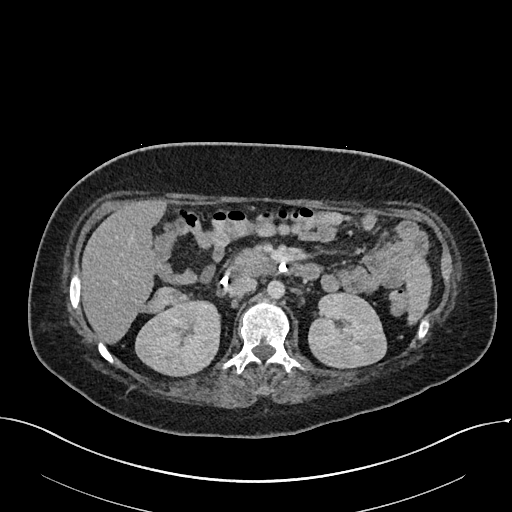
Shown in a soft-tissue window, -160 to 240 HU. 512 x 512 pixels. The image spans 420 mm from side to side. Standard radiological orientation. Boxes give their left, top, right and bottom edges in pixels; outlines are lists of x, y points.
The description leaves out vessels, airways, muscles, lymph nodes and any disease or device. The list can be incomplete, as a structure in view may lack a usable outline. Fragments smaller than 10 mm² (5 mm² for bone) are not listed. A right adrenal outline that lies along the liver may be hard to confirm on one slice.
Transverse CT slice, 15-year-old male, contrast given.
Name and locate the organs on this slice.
Liver: outline (146, 203) (166, 206) (150, 229) (153, 258) (151, 288) (124, 334) (114, 343) (108, 343) (95, 331) (84, 309) (84, 250) (108, 217) (126, 206); about 52.8 cm² on this slice. Right kidney: outline (193, 300) (211, 302) (217, 309) (220, 327) (215, 356) (202, 370) (189, 375) (172, 376) (152, 369) (135, 352) (139, 331) (157, 314); about 34.1 cm² on this slice. Large intestine at outline (162, 287) (180, 288) (190, 292) (193, 295) (189, 299) (175, 303) (155, 313) (140, 313) (143, 306) (152, 298) (156, 291); left=211, top=209, right=247, bottom=229; left=256, top=207, right=352, bottom=224; left=389, top=288, right=408, bottom=317; about 19.7 cm² on this slice. The small intestine is at outline (179, 207) (187, 211) (196, 211) (203, 231) (223, 231) (231, 225) (246, 222) (262, 224) (276, 220) (296, 224) (318, 221) (337, 226) (338, 229) (335, 237) (329, 242) (301, 240) (295, 233) (271, 237) (245, 235) (225, 246) (219, 262) (211, 256) (214, 246) (207, 249) (199, 247) (193, 233) (188, 231) (177, 236) (166, 261) (175, 274) (181, 274) (189, 267) (198, 276) (209, 264) (215, 265) (214, 274) (209, 283) (197, 281) (185, 286) (171, 285) (155, 274) (152, 233) (163, 234) (163, 224) (176, 218) (173, 211); left=301, top=262, right=324, bottom=280; outline (404, 220) (415, 222) (427, 233) (429, 255) (426, 257) (417, 249) (412, 251) (405, 265) (404, 279) (400, 286) (384, 287) (380, 285) (372, 293) (359, 294) (348, 292) (341, 286) (335, 291) (326, 291) (323, 288) (320, 280) (323, 275) (339, 270) (353, 270) (388, 242) (400, 242) (402, 238) (394, 228); left=360, top=213, right=376, bottom=231; about 58.9 cm² on this slice. Duodenum: outline (229, 268) (237, 268) (245, 273) (232, 281) (229, 289) (223, 297) (218, 297) (216, 295) (216, 288) (222, 275); left=266, top=261, right=302, bottom=275; about 5.9 cm² on this slice. The pancreas is at left=232, top=249, right=273, bottom=276; about 4.9 cm² on this slice. Spinal canal: left=252, top=345, right=275, bottom=359. The left kidney is at outline (334, 292) (359, 296) (372, 307) (387, 343) (385, 355) (379, 361) (342, 369) (322, 363) (312, 353) (308, 344) (309, 329) (313, 321) (324, 316) (318, 302) (322, 296); about 31.9 cm² on this slice. The spleen is at left=405, top=251, right=431, bottom=326; about 10.0 cm² on this slice. The skeleton is at left=70, top=277, right=80, bottom=307; left=99, top=344, right=112, bottom=361; outline (262, 303) (275, 306) (284, 314) (288, 329) (283, 340) (283, 347) (287, 355) (299, 365) (294, 365) (287, 371) (282, 363) (269, 362) (268, 360) (275, 353) (276, 349) (269, 343) (268, 336) (262, 332) (258, 342) (251, 349) (251, 352) (259, 361) (249, 361) (238, 373) (235, 364) (233, 363) (225, 367) (224, 365) (236, 356) (244, 346) (241, 329) (244, 324) (242, 320) (245, 313) (252, 307); left=419, top=322, right=427, bottom=336. The outer skin contour is at outline (173, 142) (256, 142) (342, 148) (378, 154) (426, 172) (459, 199) (481, 235) (497, 296) (497, 317) (489, 346) (464, 371) (412, 397) (290, 435) (255, 439) (172, 435) (131, 423) (95, 405) (47, 369) (32, 346) (28, 331) (28, 292) (38, 247) (54, 209) (81, 178) (126, 152).